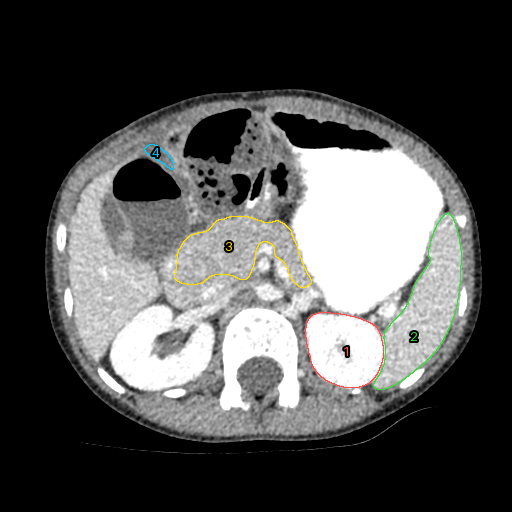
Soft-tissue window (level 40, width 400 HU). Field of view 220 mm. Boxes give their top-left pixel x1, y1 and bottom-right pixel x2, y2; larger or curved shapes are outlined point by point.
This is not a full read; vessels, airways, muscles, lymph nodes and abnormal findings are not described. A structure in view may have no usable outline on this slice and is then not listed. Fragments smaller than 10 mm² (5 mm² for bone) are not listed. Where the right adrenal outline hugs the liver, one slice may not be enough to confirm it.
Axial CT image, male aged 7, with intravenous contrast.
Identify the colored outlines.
1: left kidney
2: spleen
3: pancreas
4: gallbladder
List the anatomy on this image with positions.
- Liver: outline [110, 168, 115, 170, 96, 210, 103, 237, 118, 258, 151, 267, 157, 274, 160, 291, 119, 326, 99, 361, 95, 361, 84, 349, 76, 328, 74, 294, 68, 276, 69, 236, 74, 208, 83, 189]
- Large intestine: outline [233, 107, 248, 107, 255, 111, 287, 150, 296, 175, 294, 201, 281, 207, 276, 204, 264, 162, 253, 177, 244, 210, 218, 217, 208, 227, 189, 232, 159, 267, 117, 255, 102, 229, 99, 208, 118, 168, 134, 157, 145, 156, 172, 171, 175, 162, 164, 146, 165, 136, 211, 113]
- Right kidney: outline [153, 305, 167, 305, 172, 313, 171, 325, 152, 343, 159, 356, 175, 352, 204, 321, 213, 328, 214, 347, 208, 363, 192, 381, 165, 390, 145, 391, 128, 385, 116, 374, 110, 363, 110, 349, 120, 329, 140, 310]
- Gallbladder: x1=144 y1=144 x2=173 y2=169
- Duodenum: outline [172, 255, 175, 257, 172, 280, 177, 284, 183, 286, 197, 286, 204, 284, 216, 276, 224, 276, 231, 280, 230, 289, 219, 297, 200, 305, 187, 308, 175, 307, 166, 297, 162, 279, 164, 264]
- Pancreas: outline [229, 216, 248, 216, 264, 222, 278, 220, 284, 223, 291, 230, 311, 283, 305, 287, 294, 283, 285, 264, 275, 256, 274, 247, 266, 241, 258, 245, 253, 267, 246, 279, 215, 274, 197, 284, 177, 281, 174, 278, 176, 254, 183, 241, 191, 234, 207, 230, 216, 220]
- Spinal canal: x1=244 y1=359 x2=277 y2=390
- Small intestine: outline [264, 164, 267, 188, 272, 203, 275, 208, 280, 210, 279, 216, 273, 219, 262, 219, 251, 214, 244, 213, 248, 206, 254, 181]
- Stomach: outline [271, 108, 348, 122, 380, 134, 420, 164, 443, 193, 444, 207, 433, 226, 419, 269, 411, 279, 365, 313, 352, 314, 326, 305, 304, 263, 292, 229, 300, 191, 298, 171, 288, 148, 264, 120, 266, 111]
- Left kidney: outline [318, 312, 355, 316, 377, 327, 383, 345, 383, 358, 377, 374, 369, 383, 359, 387, 343, 387, 325, 380, 315, 371, 308, 353, 305, 327, 308, 318]
- Spleen: outline [448, 212, 455, 222, 461, 249, 459, 293, 451, 324, 439, 347, 424, 363, 396, 384, 377, 389, 373, 383, 384, 363, 384, 332, 408, 302, 416, 280, 430, 260, 428, 248, 436, 224]
- Bones: x1=56 y1=225 x2=65 y2=250; x1=64 y1=289 x2=73 y2=315; x1=98 y1=368 x2=124 y2=393; x1=164 y1=388 x2=185 y2=397; outline [248, 308, 273, 310, 282, 314, 291, 324, 297, 340, 297, 370, 301, 372, 297, 376, 298, 400, 293, 407, 279, 403, 280, 394, 277, 388, 284, 376, 283, 368, 277, 360, 263, 354, 246, 359, 236, 370, 236, 380, 241, 389, 240, 397, 248, 407, 244, 409, 231, 406, 225, 410, 220, 405, 226, 384, 222, 351, 226, 329, 238, 313]; x1=400 y1=368 x2=423 y2=388; x1=457 y1=217 x2=465 y2=226; x1=458 y1=288 x2=467 y2=315
- Skin surface: outline [273, 89, 319, 92, 371, 110, 416, 134, 445, 160, 463, 185, 476, 220, 481, 258, 477, 318, 469, 339, 450, 367, 414, 401, 371, 425, 338, 437, 302, 442, 201, 443, 178, 439, 141, 425, 113, 409, 87, 386, 66, 357, 51, 323, 46, 294, 45, 243, 50, 212, 60, 185, 76, 162, 97, 143, 127, 124, 189, 98]